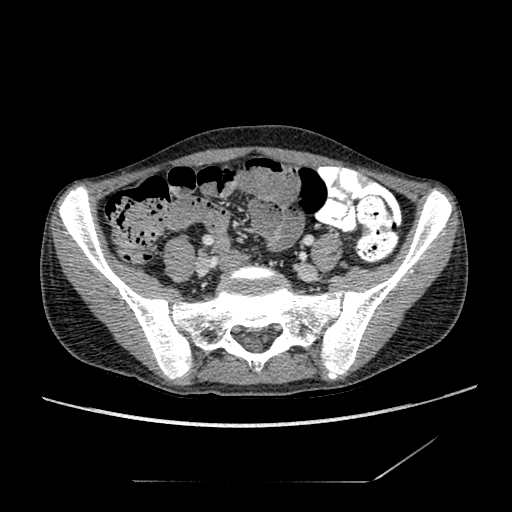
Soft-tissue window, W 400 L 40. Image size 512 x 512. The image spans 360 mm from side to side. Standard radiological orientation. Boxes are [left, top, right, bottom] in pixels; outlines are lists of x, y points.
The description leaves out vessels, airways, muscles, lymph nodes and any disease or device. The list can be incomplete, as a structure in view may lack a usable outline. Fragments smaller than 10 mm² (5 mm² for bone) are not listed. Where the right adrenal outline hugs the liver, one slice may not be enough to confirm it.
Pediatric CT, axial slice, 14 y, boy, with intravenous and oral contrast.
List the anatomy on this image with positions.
- Small intestine: outline 253,155 288,165 338,166 359,171 393,194 400,209 399,219 396,220 381,195 369,194 356,201 355,229 342,231 309,216 297,241 287,249 275,250 249,228 249,199 241,189 225,198 207,195 229,210 227,236 231,245 247,257 236,267 222,270 213,251 213,236 204,224 193,223 173,232 166,229 173,193 165,173 171,166 227,165
- Large intestine: outline 153,174 160,174 165,178 171,198 165,215 164,229 155,251 145,265 134,266 124,262 114,249 111,230 104,215 104,203 113,192; outline 369,196 378,196 383,200 390,218 397,227 397,242 394,248 385,258 377,262 364,261 356,253 356,244 361,234 361,226 357,219 357,207 361,200
- Skeleton: outline 80,187 86,191 96,236 109,268 138,295 167,302 170,320 186,340 191,355 190,365 182,375 172,378 162,370 135,312 119,290 91,262 65,226 59,211 60,206 71,191; outline 434,191 442,194 451,207 444,226 377,305 352,363 334,378 328,375 330,371 325,365 322,349 325,332 339,318 338,314 333,317 326,314 327,319 308,345 291,345 263,364 259,361 256,364 253,360 250,364 223,347 204,349 195,345 190,335 174,322 174,305 208,302 222,291 250,297 285,288 295,296 326,294 329,299 335,299 335,292 340,292 341,312 346,292 362,293 386,281 398,270 410,250 423,207 with a hole 272,322 279,323 284,331 267,351 260,354 247,352 229,334 236,324 261,327; outline 248,267 263,268 269,270 273,274 267,277 259,277 252,279 245,277 232,277 234,272 241,268
- Outer skin contour: outline 268,124 293,126 321,134 390,168 434,180 449,189 459,205 463,220 467,286 459,315 448,333 426,351 359,383 275,398 170,395 133,379 101,371 73,357 50,327 40,286 44,227 50,207 60,191 72,182 123,168 202,132